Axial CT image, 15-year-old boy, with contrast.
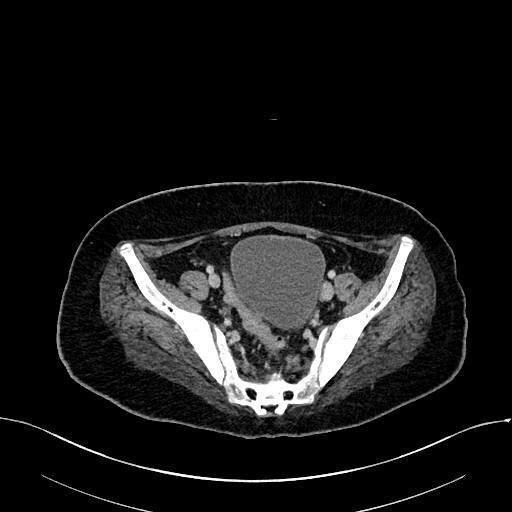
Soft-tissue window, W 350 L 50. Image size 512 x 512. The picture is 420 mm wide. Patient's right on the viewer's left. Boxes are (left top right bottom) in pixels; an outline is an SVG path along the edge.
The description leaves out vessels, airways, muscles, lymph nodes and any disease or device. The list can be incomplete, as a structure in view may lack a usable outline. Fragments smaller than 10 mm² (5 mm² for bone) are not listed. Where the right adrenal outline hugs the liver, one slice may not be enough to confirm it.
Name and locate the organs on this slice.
Large intestine: outline M221 267H223L228 274L231 284L243 305L270 328L271 336L266 346L250 331L244 328L238 311L234 307L225 302L224 279L219 270Z; 7.3 cm²
Urinary bladder: outline M258 235L303 239L317 246L323 255L324 271L315 307L306 323L297 330L274 325L245 303L237 292L231 271L232 250L240 240Z; 47.0 cm²
Rectum: (269 334 285 362); 2.1 cm²
Bones: outline M125 244L130 245L151 282L166 299L180 309L201 316L207 322L218 356L220 349L215 329L223 334L236 373L245 382L265 385L282 380L288 384H297L310 372L320 334L326 329L320 348L313 398L304 403L289 402L280 414L275 411L278 406L276 403L262 404L260 407L265 413L260 415L251 406L231 400L179 324L142 293L121 253Z with a hole M222 364L227 370L224 380L222 378Z with a hole M246 387L256 391L255 400L247 401L244 390Z with a hole M287 389L294 393L290 401H285L281 395Z; outline M404 237L411 240V248L395 292L389 301L364 326L350 353L338 370L321 386V365L324 360L326 344L334 329L340 320L363 310L380 292Z
Skin surface: outline M285 180L329 182L393 198L414 208L441 233L455 259L467 317L465 357L461 368L448 383L354 427L304 437L249 439L181 423L146 419L115 405L72 378L56 345L58 311L74 255L85 235L103 216L133 200L183 186Z